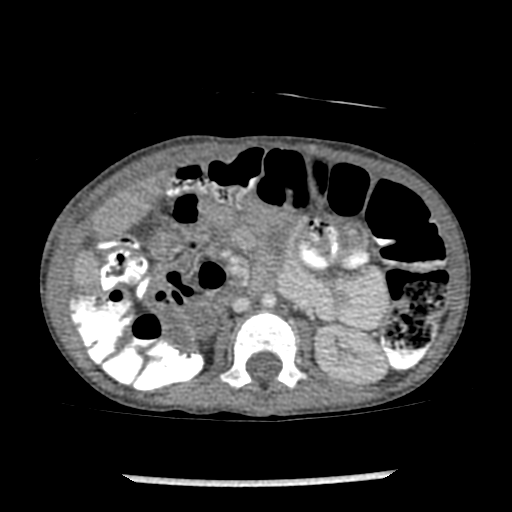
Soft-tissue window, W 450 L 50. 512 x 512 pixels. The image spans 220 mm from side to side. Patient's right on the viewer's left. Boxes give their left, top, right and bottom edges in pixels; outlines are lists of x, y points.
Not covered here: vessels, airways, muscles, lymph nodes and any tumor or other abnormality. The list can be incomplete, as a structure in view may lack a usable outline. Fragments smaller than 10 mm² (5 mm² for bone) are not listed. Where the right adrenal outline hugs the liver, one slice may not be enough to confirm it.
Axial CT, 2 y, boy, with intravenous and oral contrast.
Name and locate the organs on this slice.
Large intestine: outline (121, 235) (135, 236) (145, 250) (151, 280) (143, 305) (160, 319) (163, 338) (205, 358) (202, 370) (188, 381) (147, 390) (122, 385) (95, 365) (76, 333) (68, 311) (68, 295) (73, 290) (91, 290) (100, 282) (101, 272) (94, 245); outline (252, 143) (282, 143) (338, 160) (353, 161) (377, 174) (407, 183) (424, 198) (445, 239) (450, 292) (437, 336) (416, 366) (408, 370) (393, 369) (381, 346) (380, 331) (388, 303) (383, 278) (373, 258) (350, 271) (319, 271) (300, 261) (296, 250) (296, 230) (307, 213) (290, 215) (259, 205) (249, 210) (235, 210) (215, 203) (196, 190) (185, 191) (172, 199) (165, 197) (166, 181) (173, 162) (229, 157) (238, 148); about 70.2 cm² on this slice
Liver: left=73, top=249, right=99, bottom=288; outline (161, 171) (167, 172) (161, 191) (150, 209) (138, 220) (113, 236) (103, 235) (93, 227) (91, 221) (92, 215) (114, 196) (129, 186); about 6.1 cm² on this slice
Small intestine: outline (187, 192) (197, 192) (216, 206) (235, 212) (247, 213) (258, 208) (290, 218) (298, 216) (292, 249) (296, 261) (307, 270) (339, 276) (373, 264) (379, 273) (385, 303) (379, 326) (367, 330) (336, 321) (316, 322) (275, 291) (255, 295) (241, 292) (226, 307) (215, 335) (204, 349) (194, 351) (168, 340) (164, 336) (162, 318) (145, 304) (154, 276) (146, 246) (136, 234) (155, 207); about 39.1 cm² on this slice
Spinal canal: left=246, top=353, right=281, bottom=382
Left kidney: outline (334, 324) (345, 328) (356, 328) (376, 341) (388, 362) (388, 370) (382, 378) (371, 383) (352, 383) (332, 379) (324, 373) (316, 360) (315, 338) (321, 329); about 6.3 cm² on this slice
Skeleton: outline (265, 312) (277, 316) (290, 327) (296, 347) (293, 363) (305, 376) (300, 377) (292, 387) (281, 382) (277, 378) (283, 367) (282, 360) (274, 351) (261, 349) (252, 353) (245, 362) (245, 370) (250, 381) (239, 387) (233, 386) (224, 381) (221, 376) (228, 372) (234, 364) (234, 346) (238, 332) (252, 316)
Outer skin contour: outline (196, 134) (251, 141) (311, 138) (350, 144) (406, 166) (439, 195) (457, 221) (467, 250) (469, 301) (453, 348) (426, 381) (402, 397) (359, 411) (315, 419) (274, 419) (136, 409) (105, 397) (78, 374) (52, 338) (40, 299) (40, 264) (52, 226) (74, 195) (118, 160) (164, 140)